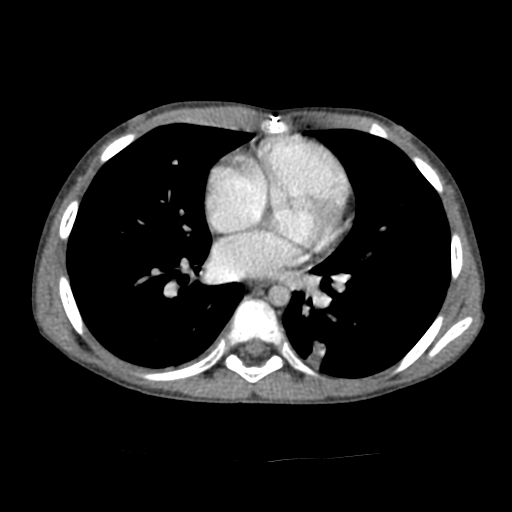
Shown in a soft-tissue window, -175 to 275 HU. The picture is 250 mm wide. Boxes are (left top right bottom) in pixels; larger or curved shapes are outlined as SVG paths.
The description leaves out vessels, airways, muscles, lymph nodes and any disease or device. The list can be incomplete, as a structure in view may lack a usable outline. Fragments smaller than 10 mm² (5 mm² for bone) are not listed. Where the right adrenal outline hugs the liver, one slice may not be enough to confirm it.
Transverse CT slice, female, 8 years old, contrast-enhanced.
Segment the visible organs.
| Label | Position |
|---|---|
| Right lung | outline M170 124L221 128L246 132L251 136L218 157L207 172L203 215L211 243L203 262L191 263L183 256L173 268L188 278V286L195 282L204 286L237 284L241 288V298L215 338L200 353L181 363L150 367L119 357L90 330L72 290L67 253L82 199L99 170L145 134Z with a hole M168 187L172 190L170 202L161 204L159 199L167 197Z with a hole M184 222L192 228L188 238L181 229Z with a hole M154 266L178 279L182 287L176 298L169 300L161 293L168 279L165 276H156L139 286L133 285Z |
| Heart | outline M284 134L310 138L325 146L338 159L355 201L352 225L332 252L300 273L281 279H261L235 273L224 266L212 244L204 207L206 180L213 165L236 148L260 136Z |
| Spinal canal | (244 338 266 355) |
| Esophagus | (244 280 260 297) |
| Left lung | outline M317 130H357L397 147L439 197L449 227V283L433 320L402 357L361 377H340L322 371L328 350L326 344L313 339L311 350L302 356L291 343L282 321L295 292L303 295L300 314L304 318L315 310L332 322L338 321L328 310L335 300L321 287L323 276L312 270L336 250L352 229L356 218V194L344 165L331 146L312 134Z with a hole M338 271L352 275L342 294L329 285V276Z |
| Bones | (59 202 77 237); outline M63 278L66 280L69 286L80 317L81 331L79 332L72 325L61 300L59 286L60 281Z; (102 135 133 160); outline M222 340L224 342V349L220 357L211 365L201 371L192 375L171 380H156L151 379L149 377L153 374L180 370L201 361L215 350Z; outline M231 355L235 356L247 368H259L274 356H277L281 359V366L261 377L258 380L250 382L227 366L226 359Z; (229 300 281 343); (263 120 286 133); outline M285 342L292 354L309 369L310 373L294 366L283 354L282 348Z; (370 124 386 136); outline M438 318H441V325L428 346L407 367L399 369L407 354Z; (415 158 442 190); outline M468 317L471 318V321L468 326L459 335L450 340L435 354L431 356L430 352L448 330L453 325Z; (451 236 462 276) |
| Skin surface | outline M190 101H228L273 109L327 107L364 110L394 122L427 146L448 170L461 193L480 253L484 280L483 322L470 349L449 367L407 387L356 401L317 404L211 403L158 397L106 379L57 350L39 330L32 310L36 251L57 194L81 158L108 132L155 108Z |